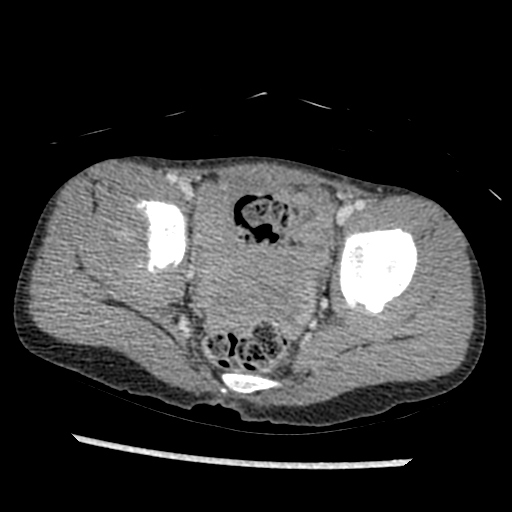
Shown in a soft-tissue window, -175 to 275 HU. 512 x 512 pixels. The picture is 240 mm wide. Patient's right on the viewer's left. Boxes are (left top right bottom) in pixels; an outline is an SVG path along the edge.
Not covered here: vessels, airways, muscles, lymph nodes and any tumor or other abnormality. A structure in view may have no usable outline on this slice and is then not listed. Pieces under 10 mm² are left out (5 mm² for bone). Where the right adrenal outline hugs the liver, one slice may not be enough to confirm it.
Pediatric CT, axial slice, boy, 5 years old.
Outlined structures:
| Organ or tissue | Where |
|---|---|
| Rectum | outline M215 316L259 317L282 323L290 338L283 360L275 369L266 373L230 371L214 367L204 357L200 342L205 323Z |
| Large intestine | outline M260 188H271L286 194L293 204L295 221L291 234L283 245L265 249H244L236 244L232 235V204L240 194Z |
| Bones | outline M143 200L172 204L178 208L184 219L185 249L181 260L176 265L171 262L163 268L154 266L155 272L149 271L147 267L150 259V250L148 247L150 223L144 211L146 208L144 206L142 208L137 207Z; (220 388 225 393); outline M234 373L257 376L276 382L277 384L267 388L255 389L250 392L237 391L231 388L222 377L224 374Z; outline M396 228L411 236L416 249L417 260L409 283L375 314L359 302L351 307L340 285V263L346 239L355 233Z |
| Skin surface | outline M128 156L180 160L230 156L280 158L404 188L432 200L458 225L481 273L485 296V335L472 370L458 385L429 399L344 423L292 427L249 421L220 407H175L113 389L38 357L21 341L14 322L16 285L36 224L50 198L71 177L98 162Z |